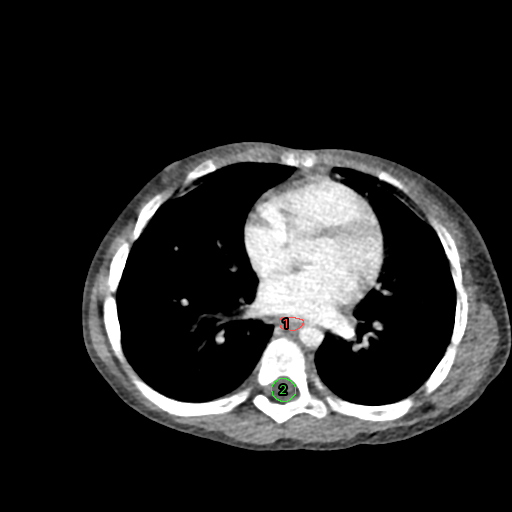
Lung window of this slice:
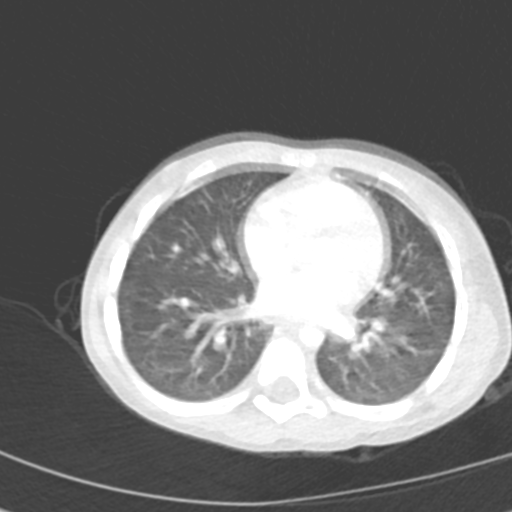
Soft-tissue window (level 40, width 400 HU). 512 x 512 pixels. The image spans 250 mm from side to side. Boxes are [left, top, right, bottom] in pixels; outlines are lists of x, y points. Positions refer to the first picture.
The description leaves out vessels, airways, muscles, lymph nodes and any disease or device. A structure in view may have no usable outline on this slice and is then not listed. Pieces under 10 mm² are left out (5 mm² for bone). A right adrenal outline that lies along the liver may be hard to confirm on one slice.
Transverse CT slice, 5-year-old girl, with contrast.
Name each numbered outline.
1: esophagus
2: spinal canal
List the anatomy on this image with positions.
Right lung: outline 236,164 275,164 289,173 255,198 241,226 241,254 247,260 249,276 256,281 253,298 247,301 241,295 237,305 231,309 198,313 185,333 190,336 201,322 213,321 211,329 195,349 195,356 210,337 217,350 223,347 226,325 232,322 258,322 261,328 269,329 269,335 251,370 232,389 202,401 178,399 155,389 128,360 118,318 118,288 135,243 156,213 210,180 214,173 with a hole 232,260 240,267 235,274 227,268 with a hole 172,297 186,297 191,303 183,308 169,302
Right nipple region: [161, 162, 179, 181]
Heart: outline 306,178 330,180 356,192 377,219 383,247 377,277 356,303 313,316 285,313 270,303 245,244 246,221 256,201 282,184
Spinal canal: outline 279,378 286,378 290,380 295,386 295,394 287,401 280,401 272,395 271,386 274,381
Esophagus: [279, 317, 303, 330]
Left lung: outline 356,174 374,179 377,188 396,198 431,229 443,250 455,291 451,334 431,372 410,393 375,405 357,403 335,393 324,382 316,366 316,353 328,336 335,342 347,344 351,358 363,350 368,352 375,342 381,344 380,333 386,329 386,322 374,317 368,328 362,331 361,326 367,321 358,318 356,311 372,292 394,299 394,292 384,285 382,279 390,261 386,223 370,193 351,185
Bones: outline 109,297 114,300 119,325 119,354 115,351 112,346 104,321 104,307 106,300; outline 125,243 127,244 127,255 125,258 125,262 117,284 115,288 111,290 108,284 110,266 117,251; outline 157,196 159,197 159,203 157,207 145,221 138,235 134,237 134,230 141,211 149,202; outline 135,381 141,382 153,391 170,400 183,403 201,404 230,398 236,395 240,395 244,392 246,393 246,395 242,401 237,403 227,411 213,414 184,416 170,413 158,406 144,395; [189, 160, 214, 177]; outline 280,338 286,339 298,348 303,358 307,391 323,404 325,408 323,416 318,417 303,411 295,413 282,422 278,422 254,403 254,399 258,395 264,396 272,404 280,405 293,402 300,397 299,388 287,375 279,375 265,385 258,380 262,359 268,346 274,340; [286, 155, 297, 164]; [303, 158, 312, 166]; outline 328,398 336,403 346,402 362,406 384,406 396,404 406,400 408,400 411,403 402,415 393,419 375,421 362,419 354,415 348,415 338,411 332,407 328,401; [379, 173, 401, 186]; outline 449,348 454,348 455,350 450,368 443,380 435,388 428,391 427,382 438,364 446,355; [439, 228, 461, 277]; outline 462,299 466,299 467,303 466,324 463,334 459,338 459,340 457,342 454,342 452,337 454,334 455,327 456,307 458,301
Skin surface: outline 236,142 341,148 374,154 422,174 465,210 487,247 510,305 511,322 510,362 470,406 436,427 394,442 330,450 253,450 162,425 132,408 112,389 88,353 82,328 84,285 100,242 131,198 165,166 190,154